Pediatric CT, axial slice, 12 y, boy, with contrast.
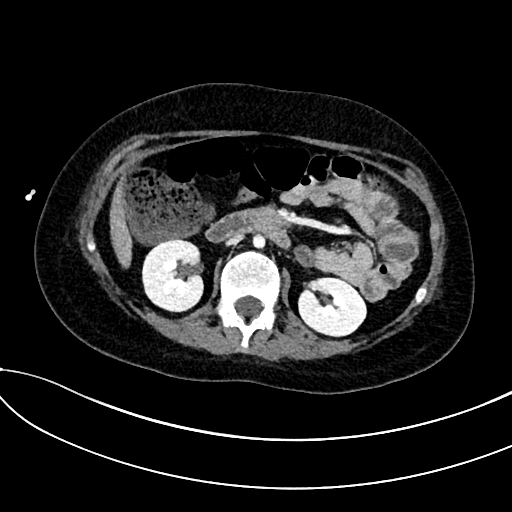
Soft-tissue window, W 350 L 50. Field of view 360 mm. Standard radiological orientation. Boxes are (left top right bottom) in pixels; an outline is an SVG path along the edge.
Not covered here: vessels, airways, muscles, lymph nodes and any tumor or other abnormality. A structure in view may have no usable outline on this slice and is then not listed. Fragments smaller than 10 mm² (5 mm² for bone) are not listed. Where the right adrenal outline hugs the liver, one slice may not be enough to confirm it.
On this slice:
Spinal canal: (234 296 262 315)
Liver: outline M122 175L123 184L121 192V206L132 241V256L130 265L127 269H124L116 258L110 237L111 203L116 186Z
Pancreas: outline M257 207L270 208L275 210L284 220L291 225L289 229L287 231L282 226L272 225L267 229V237H265L261 233L252 232V217L242 210Z
Duodenum: outline M235 211L246 214L251 219V225L249 228L245 232L235 233L221 241L214 242L207 239L205 235L207 230L226 215Z; (268 226 290 248)
Small intestine: outline M228 135L238 139L248 151L262 145L297 146L311 154L324 151L332 155H347L377 172L401 200L399 218L417 232L420 240L419 253L411 263L412 271L401 286L391 290L381 301L369 303L351 283L316 267L318 247L345 250L354 241L363 242L370 248L373 269L384 260L376 240L362 230L347 209L339 205L316 206L309 201L297 206L288 205L279 200L280 191L241 204L229 203L227 199L234 198L240 189L239 181L232 173L223 179L196 175L187 181H179L167 173L165 160L171 148Z
Large intestine: outline M144 167L157 169L176 182L195 185L202 199L215 205L216 214L213 220L189 237L171 238L151 246L138 244L124 210L123 190L126 175Z; (293 244 316 267)
Right kidney: outline M171 240L190 242L196 246L200 254L199 262L177 259L176 266L170 273L174 279L179 278L184 282L189 276L197 274L203 282V291L197 302L180 312L169 311L153 303L144 289L142 279L143 264L148 253L159 244Z
Left kidney: outline M321 277L343 280L362 297L365 303L366 316L352 333L339 337L327 335L314 330L302 319L298 309V299L303 291L309 289L307 285L311 280Z with a hole M311 289L330 293L334 298L333 304L322 307L310 291Z
Bones: outline M246 252H254L270 260L277 269L279 281L277 295L272 305L271 327L255 329L248 337L245 347L242 345V331L237 326H226L219 310L222 300V272L233 258Z with a hole M248 293L259 298L265 308L247 326L236 314L233 302Z; (416 288 425 301)
Skin surface: outline M212 82L254 84L354 100L390 117L426 148L459 199L473 257L471 314L461 337L443 358L427 369L393 383L348 393L316 395L249 381L180 379L133 367L94 351L63 325L42 292L34 260L36 229L44 202L58 174L78 147L120 112L173 90Z